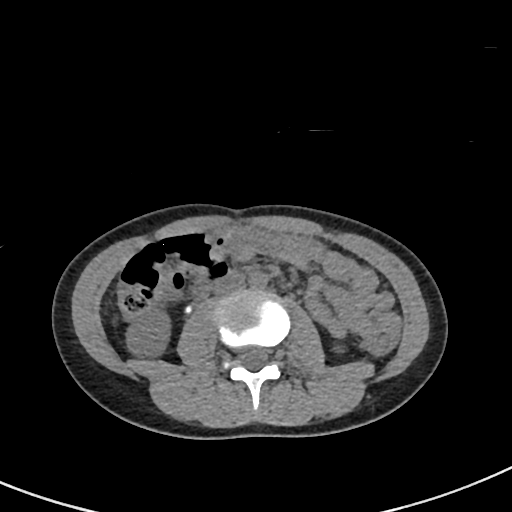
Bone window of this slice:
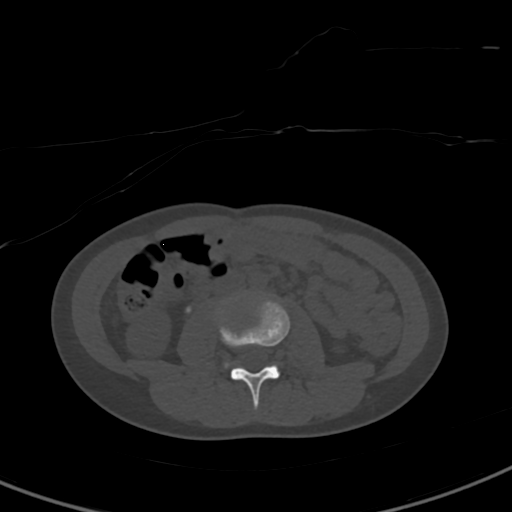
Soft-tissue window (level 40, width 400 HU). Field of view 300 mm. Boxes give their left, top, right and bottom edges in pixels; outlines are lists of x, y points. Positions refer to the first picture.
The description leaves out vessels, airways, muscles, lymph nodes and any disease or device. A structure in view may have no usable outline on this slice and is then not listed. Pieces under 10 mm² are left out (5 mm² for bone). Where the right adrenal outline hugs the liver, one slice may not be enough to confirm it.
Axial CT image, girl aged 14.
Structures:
[{"structure": "large intestine", "location": ["outline (233, 223) (313, 238) (323, 243) (326, 249) (321, 259) (310, 260) (282, 249) (242, 244) (202, 268) (194, 276) (186, 298) (166, 308) (147, 308) (128, 322) (122, 319) (116, 301) (116, 279) (124, 262) (137, 248) (156, 238)", "left=358, top=333, right=400, bottom=356"], "area": "about 30.7 cm² on this slice"},
{"structure": "right kidney", "location": ["left=125, top=309, right=170, bottom=358"], "area": "about 6.2 cm² on this slice"},
{"structure": "duodenum", "location": ["outline (220, 260) (226, 260) (228, 262) (230, 272) (218, 280) (212, 286) (210, 293) (204, 299) (200, 301) (196, 300) (192, 296) (192, 287) (197, 276) (203, 270)"], "area": "about 2.9 cm² on this slice"},
{"structure": "small intestine", "location": ["outline (243, 245) (256, 246) (286, 252) (298, 258) (309, 261) (312, 265) (312, 268) (310, 271) (306, 272) (282, 259) (264, 254) (258, 254) (245, 261) (233, 261) (231, 258) (231, 253)", "outline (328, 249) (351, 257) (361, 266) (367, 265) (375, 271) (379, 284) (375, 292) (387, 290) (395, 297) (392, 311) (401, 318) (400, 331) (385, 332) (375, 339) (369, 339) (349, 330) (342, 338) (338, 338) (311, 317) (304, 302) (309, 276) (319, 275) (330, 285) (351, 289) (348, 284) (329, 277) (322, 268) (320, 263)"], "area": "about 22.6 cm² on this slice"},
{"structure": "left kidney", "location": ["left=332, top=340, right=348, bottom=353"]},
{"structure": "skeleton", "location": ["outline (267, 301) (278, 304) (285, 311) (289, 320) (287, 333) (279, 342) (269, 346) (259, 344) (234, 346) (226, 343) (222, 339) (220, 332) (222, 327) (239, 336) (242, 332) (257, 326) (261, 319) (261, 307)", "outline (271, 365) (275, 365) (277, 367) (279, 376) (274, 379) (265, 379) (261, 383) (259, 387) (258, 405) (256, 408) (254, 408) (252, 394) (248, 385) (243, 380) (232, 379) (230, 376) (230, 372) (235, 367) (242, 367) (251, 373) (256, 373) (264, 367)"]},
{"structure": "outer skin contour", "location": ["outline (194, 203) (236, 208) (264, 204) (314, 208) (363, 222) (399, 241) (428, 270) (445, 307) (445, 347) (430, 377) (410, 399) (375, 421) (346, 431) (309, 437) (189, 439) (138, 427) (103, 408) (77, 384) (56, 346) (52, 329) (56, 286) (69, 263) (107, 231) (154, 210)"]}]